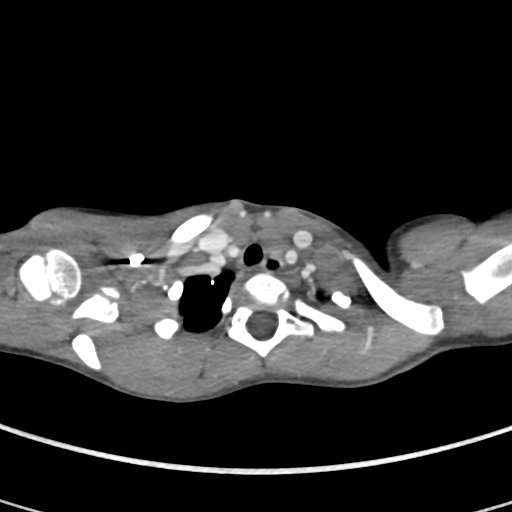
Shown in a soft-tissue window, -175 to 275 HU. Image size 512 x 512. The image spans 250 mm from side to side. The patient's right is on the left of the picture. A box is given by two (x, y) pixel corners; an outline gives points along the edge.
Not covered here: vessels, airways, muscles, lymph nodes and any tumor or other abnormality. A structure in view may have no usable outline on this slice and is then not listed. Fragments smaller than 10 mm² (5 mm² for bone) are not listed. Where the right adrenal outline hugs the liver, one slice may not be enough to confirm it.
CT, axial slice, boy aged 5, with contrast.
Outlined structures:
| Organ or tissue | Where |
|---|---|
| Spinal canal | (248, 312)-(277, 340) |
| Right lung | (180, 272)-(233, 331) |
| Esophagus | (263, 256)-(283, 272) |
| Bones | (20, 250)-(80, 300); (53, 300)-(62, 303); outline (80, 334) (85, 334) (90, 338) (100, 364) (99, 368) (93, 368) (89, 366) (74, 350) (72, 342); (73, 294)-(118, 322); (102, 288)-(118, 297); (155, 318)-(177, 338); (168, 281)-(182, 300); outline (199, 215) (205, 215) (211, 218) (209, 225) (204, 230) (191, 239) (172, 241) (172, 236) (174, 232) (184, 222); (222, 298)-(231, 312); outline (240, 307) (246, 307) (251, 310) (244, 326) (246, 331) (258, 341) (266, 341) (273, 337) (279, 324) (277, 311) (280, 309) (286, 311) (301, 322) (311, 325) (313, 333) (311, 335) (288, 334) (263, 356) (254, 349) (230, 337) (228, 333) (232, 326) (232, 318); (245, 274)-(288, 304); outline (297, 301) (339, 320) (344, 326) (343, 329) (340, 331) (329, 331) (322, 329) (311, 318) (302, 315) (298, 312) (296, 309); (332, 291)-(350, 308); outline (355, 258) (361, 261) (376, 277) (403, 298) (418, 304) (439, 308) (443, 322) (442, 328) (433, 334) (420, 333) (389, 315) (377, 303) (366, 287) (354, 264); outline (510, 244) (510, 284) (481, 303) (467, 291) (463, 272) (471, 271) (492, 254) |
| Skin surface | outline (216, 200) (245, 200) (299, 208) (322, 216) (374, 245) (380, 244) (405, 222) (421, 216) (455, 214) (477, 219) (510, 210) (510, 344) (443, 353) (386, 381) (363, 387) (342, 389) (271, 382) (189, 403) (136, 397) (65, 367) (1, 352) (1, 232) (16, 228) (41, 212) (62, 206) (152, 215) |